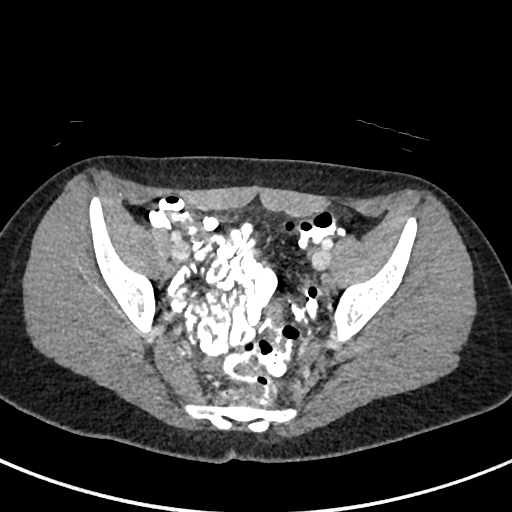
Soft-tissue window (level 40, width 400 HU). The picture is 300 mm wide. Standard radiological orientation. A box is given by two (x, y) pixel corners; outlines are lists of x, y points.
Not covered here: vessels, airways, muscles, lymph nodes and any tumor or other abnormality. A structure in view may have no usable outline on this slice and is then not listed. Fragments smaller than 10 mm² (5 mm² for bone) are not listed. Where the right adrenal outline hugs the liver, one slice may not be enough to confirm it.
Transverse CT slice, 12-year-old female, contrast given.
On this slice:
- Small intestine: outline (172, 194) (199, 212) (251, 223) (277, 275) (277, 287) (261, 311) (253, 338) (216, 357) (204, 356) (191, 345) (168, 303) (168, 283) (191, 256) (192, 245) (178, 229) (151, 226) (146, 219) (146, 207) (150, 201); 43.0 cm²
- Large intestine: outline (305, 274) (315, 277) (322, 286) (321, 311) (298, 342) (275, 401) (263, 406) (218, 396) (219, 361) (256, 338) (256, 329) (270, 300); outline (323, 209) (331, 209) (335, 212) (337, 218) (345, 229) (345, 234) (334, 239) (330, 237) (324, 238) (319, 242) (313, 253) (309, 257) (306, 257) (300, 252) (296, 241) (281, 229) (280, 221) (287, 218) (303, 218) (311, 216); 30.6 cm²
- Bones: outline (95, 197) (100, 202) (108, 237) (118, 257) (128, 268) (144, 276) (151, 284) (154, 313) (148, 332) (138, 329) (127, 316) (100, 271) (89, 217) (90, 203); outline (189, 405) (207, 407) (245, 406) (266, 411) (283, 411) (290, 409) (294, 410) (295, 414) (286, 421) (269, 421) (268, 426) (262, 431) (254, 431) (248, 426) (252, 423) (263, 421) (264, 419) (262, 417) (242, 421) (227, 415) (222, 415) (221, 418) (231, 424) (228, 428) (224, 429) (214, 425) (207, 418) (197, 418) (192, 416) (186, 409) (186, 407); outline (412, 217) (416, 222) (416, 233) (408, 262) (398, 286) (359, 330) (347, 339) (339, 341) (334, 315) (342, 295) (350, 286) (372, 278) (387, 263) (406, 222)
- Skin surface: outline (116, 154) (308, 160) (402, 172) (434, 184) (474, 221) (510, 274) (510, 400) (476, 417) (390, 445) (332, 459) (284, 464) (206, 463) (167, 457) (69, 433) (2, 403) (1, 226) (44, 182) (62, 169) (86, 158)